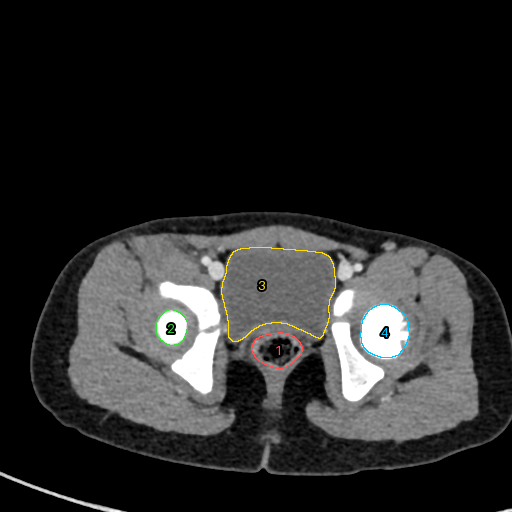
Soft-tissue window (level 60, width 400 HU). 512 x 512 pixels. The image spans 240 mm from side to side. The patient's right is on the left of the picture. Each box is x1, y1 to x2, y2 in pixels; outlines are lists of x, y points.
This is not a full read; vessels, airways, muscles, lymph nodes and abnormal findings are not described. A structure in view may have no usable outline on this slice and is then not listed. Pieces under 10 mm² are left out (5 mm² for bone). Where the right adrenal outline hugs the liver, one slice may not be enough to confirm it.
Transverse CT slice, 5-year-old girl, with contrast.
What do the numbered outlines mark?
1: rectum
2: right femoral head
3: urinary bladder
4: left femoral head
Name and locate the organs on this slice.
- Right femoral head: x1=155 y1=309 x2=187 y2=345
- Urinary bladder: outline [249, 247, 307, 250, 330, 257, 335, 288, 329, 300, 328, 322, 320, 338, 280, 322, 260, 325, 238, 341, 228, 337, 222, 281, 232, 252]
- Rectum: x1=251 y1=332 x2=302 y2=368
- Left femoral head: x1=360 y1=304 x2=409 y2=357
- Other bones: outline [163, 282, 202, 287, 209, 291, 217, 304, 219, 321, 203, 330, 206, 333, 219, 330, 212, 357, 211, 389, 206, 393, 196, 389, 172, 369, 172, 364, 194, 344, 200, 329, 198, 317, 183, 302, 164, 297, 161, 294, 160, 285]; outline [335, 322, 347, 322, 349, 324, 350, 339, 356, 350, 367, 361, 383, 370, 383, 376, 362, 397, 355, 401, 347, 399, 342, 392, 340, 359, 332, 333, 332, 325]; x1=334 y1=290 x2=353 y2=316
- Skin surface: outline [255, 210, 314, 214, 412, 236, 450, 250, 476, 266, 492, 283, 510, 313, 510, 428, 478, 447, 426, 465, 370, 471, 344, 478, 294, 479, 216, 473, 143, 459, 95, 443, 54, 418, 35, 393, 30, 353, 43, 306, 54, 282, 72, 257, 103, 236, 150, 220]